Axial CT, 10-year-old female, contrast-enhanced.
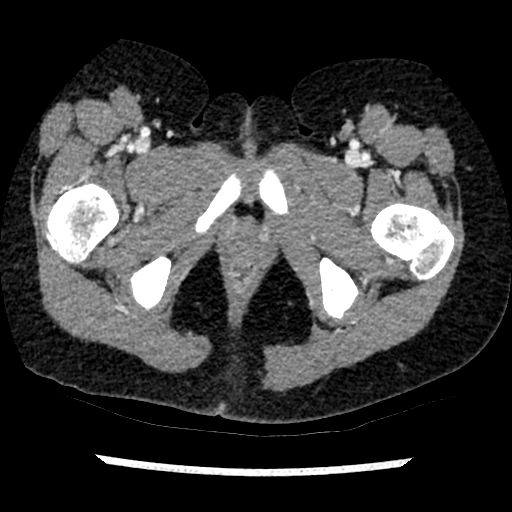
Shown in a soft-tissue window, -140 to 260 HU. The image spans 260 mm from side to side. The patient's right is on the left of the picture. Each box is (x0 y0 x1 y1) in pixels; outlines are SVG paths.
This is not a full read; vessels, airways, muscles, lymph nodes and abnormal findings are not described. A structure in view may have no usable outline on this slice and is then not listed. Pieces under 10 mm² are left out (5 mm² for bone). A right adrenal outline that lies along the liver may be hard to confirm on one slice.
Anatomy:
- Right proximal femur: outline M87 182L97 184L108 191L118 209L119 221L83 262L74 264L60 256L50 245L46 237V221L50 208L64 192Z
- Rectum: outline M234 259L252 260L257 267V275L255 279L248 287L244 289H238L230 278L228 272V265Z
- Urinary bladder: outline M244 216H250L254 218L259 226L258 240L254 245L249 247L239 246L235 242L232 233L234 223Z
- Left proximal femur: outline M393 203L411 204L431 211L454 235L453 247L446 264L437 274L425 281L419 280L409 269V261L384 250L371 235V225L376 215Z
- Other bones: outline M160 256H163L170 261V272L168 274L166 285L161 298L155 305L147 309L138 303L133 296L130 278L135 272Z; outline M233 174L239 180V195L213 220L205 231H196L195 225L198 218L207 209L223 183Z; outline M267 170H272L282 185L283 192L287 202V211L285 213L281 214L275 212L260 196L259 183Z; outline M323 258L329 259L342 269L351 278L358 291L351 305L344 311L340 318L331 316L323 307L321 280L319 274V263Z
- Skin surface: outline M123 41L142 42L167 50L191 64L214 90L249 97L284 94L315 70L348 60L401 58L417 62L431 71L460 103L477 129L510 211V300L486 345L462 367L421 387L342 415L287 425L241 423L140 401L89 395L35 373L20 353L1 300V211L26 144L51 103L86 65L109 47Z